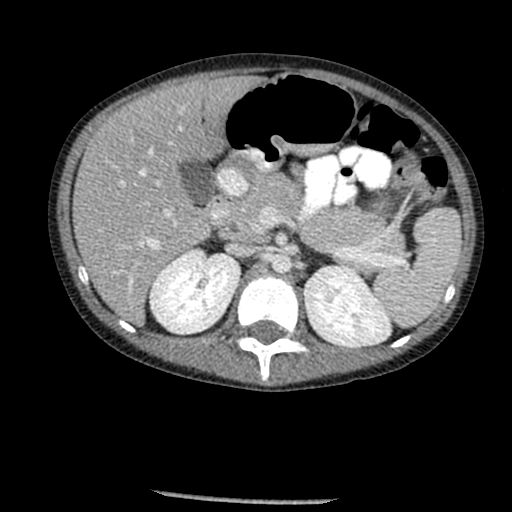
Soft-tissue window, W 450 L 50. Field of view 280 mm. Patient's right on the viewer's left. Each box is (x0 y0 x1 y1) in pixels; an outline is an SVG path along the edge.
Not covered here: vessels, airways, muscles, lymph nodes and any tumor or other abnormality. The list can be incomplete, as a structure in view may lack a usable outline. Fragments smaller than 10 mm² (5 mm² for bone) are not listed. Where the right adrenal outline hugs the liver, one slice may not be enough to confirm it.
Axial CT image, 8 y, female, with intravenous and oral contrast.
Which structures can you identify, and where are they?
[{"structure": "liver", "location": ["outline M240 75H259L266 79L230 104L223 123L225 147L206 159L185 157L178 164L187 197L196 207L207 212L209 231L154 274L144 296L145 320L141 325L131 323L107 304L82 259L76 241L72 202L84 152L104 121L123 104L142 94L187 80Z"], "area": "73.1 cm²"},
{"structure": "right kidney", "location": ["outline M193 248H198L206 257L224 254L233 258L239 266V279L216 321L198 331L176 334L154 318L149 295L160 272Z"], "area": "17.0 cm²"},
{"structure": "gallbladder", "location": ["outline M185 159L204 160L211 166L214 176V191L209 199L202 202H197L191 198L182 180L180 171V163Z"], "area": "3.6 cm²"},
{"structure": "duodenum", "location": ["outline M229 161H237L245 167L249 174L250 183L243 194L233 220L225 227H217L208 217L207 205L216 192V172L220 165Z"], "area": "5.8 cm²"},
{"structure": "stomach", "location": ["outline M283 74L312 77L342 87L353 98L356 112L351 126L337 144L288 150L282 161L271 164L265 161L259 149H235L227 138L225 123L231 108L242 96Z"], "area": "24.9 cm²"},
{"structure": "pancreas", "location": ["outline M267 174H280L299 186L302 194V202L299 209L294 213H286L276 205L267 203L261 208L255 222L245 233L237 235L226 234L225 231L230 229L237 220L253 180L258 176Z", "outline M325 208H337L348 214L365 213L382 219L387 224L388 237L350 246H331L317 241L306 233L300 223L305 218Z"], "area": "14.3 cm²"},
{"structure": "spinal canal", "location": ["outline M259 321H271L279 329L277 336L267 344L258 340L250 332L252 326Z"]},
{"structure": "small intestine", "location": ["outline M346 144L361 146L388 156L391 162L389 181L378 190L365 191L351 203L329 204L303 214L301 211L305 201L304 165L311 159L333 154Z"], "area": "12.8 cm²"},
{"structure": "left kidney", "location": ["outline M325 266L350 268L364 280L389 318L391 330L387 337L371 345L345 346L326 341L313 329L305 307V283Z"], "area": "15.8 cm²"},
{"structure": "large intestine", "location": ["outline M369 99L385 102L401 110L439 145L451 173V188L444 200L424 204L397 193L391 184L393 165L390 156L383 150L354 141L352 133L358 124L359 108Z"], "area": "17.5 cm²"},
{"structure": "spleen", "location": ["outline M441 206H449L459 215V258L433 310L419 323L402 327L392 319L376 296L374 283L382 271H408L412 268L419 247L413 238L414 226L423 214Z"], "area": "17.9 cm²"},
{"structure": "bones", "location": ["(78 265 89 284)", "(119 320 134 331)", "outline M269 276L284 281L295 294L297 318L291 331L270 319H259L245 325L240 323L238 306L243 291L250 282L265 279Z", "outline M250 337L254 338L264 345H269L281 338H285L299 343L305 348V350L289 352L284 351L272 354L269 360V373L267 377L263 379L260 373V363L258 356L252 351L244 350L240 347V342L244 338Z", "(392 336 409 347)", "(445 286 454 301)"]},
{"structure": "skin surface", "location": ["outline M238 53L308 56L361 70L417 102L444 127L464 153L481 198V262L460 318L447 336L424 356L380 376L329 387L297 391L239 389L180 377L135 361L104 342L75 309L58 273L48 233L52 173L68 134L92 107L137 80L185 62Z"]}]